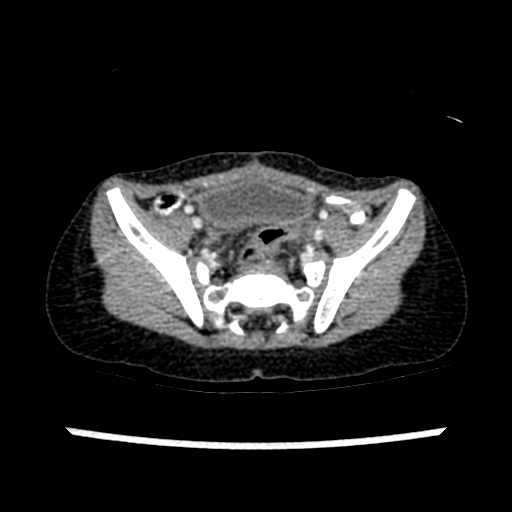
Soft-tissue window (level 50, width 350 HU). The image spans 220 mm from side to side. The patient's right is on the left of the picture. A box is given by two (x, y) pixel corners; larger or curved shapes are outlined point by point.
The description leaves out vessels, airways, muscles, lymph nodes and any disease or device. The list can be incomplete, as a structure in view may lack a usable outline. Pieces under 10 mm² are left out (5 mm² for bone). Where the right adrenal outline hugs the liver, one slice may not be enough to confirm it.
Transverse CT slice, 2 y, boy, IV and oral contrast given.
On this slice:
Small intestine: (152, 190)-(186, 215); 1.2 cm²
Urinary bladder: outline (248, 181) (262, 181) (307, 196) (310, 199) (308, 214) (286, 223) (256, 221) (222, 227) (200, 209) (196, 199) (199, 193); 7.3 cm²
Large intestine: outline (272, 224) (295, 225) (299, 228) (299, 233) (297, 236) (284, 240) (281, 243) (278, 256) (272, 257) (266, 255) (245, 267) (238, 268) (236, 264) (238, 257) (250, 235) (257, 229); outline (321, 192) (350, 196) (365, 201) (371, 208) (371, 218) (368, 222) (362, 225) (351, 225) (348, 220) (348, 214) (345, 211) (330, 207) (320, 200) (319, 195); 4.7 cm²
Bones: outline (114, 188) (119, 189) (133, 214) (154, 239) (185, 258) (191, 282) (202, 309) (203, 318) (200, 326) (189, 316) (176, 293) (156, 267) (128, 240) (121, 230) (107, 195) (107, 192); (196, 262)-(208, 284); outline (258, 273) (274, 275) (295, 290) (309, 288) (313, 293) (313, 297) (303, 317) (296, 320) (292, 307) (285, 302) (278, 302) (265, 307) (250, 307) (239, 301) (231, 300) (224, 306) (220, 314) (206, 307) (203, 297) (208, 287) (215, 286) (219, 288) (211, 291) (207, 296) (208, 300) (215, 304) (226, 295) (228, 291) (226, 284) (231, 284) (243, 276); (230, 320)-(242, 334); (276, 324)-(285, 332); (304, 260)-(325, 286); outline (400, 189) (407, 190) (415, 198) (402, 226) (390, 242) (360, 270) (343, 295) (329, 324) (324, 330) (318, 332) (314, 326) (316, 311) (328, 283) (333, 261) (336, 258) (351, 255) (371, 238) (390, 212)
Skin surface: outline (219, 151) (290, 152) (344, 172) (394, 176) (417, 186) (445, 228) (465, 277) (467, 314) (452, 348) (426, 363) (345, 379) (318, 382) (265, 380) (237, 384) (173, 379) (134, 367) (93, 361) (69, 350) (55, 334) (47, 315) (46, 277) (58, 241) (87, 195) (110, 176)